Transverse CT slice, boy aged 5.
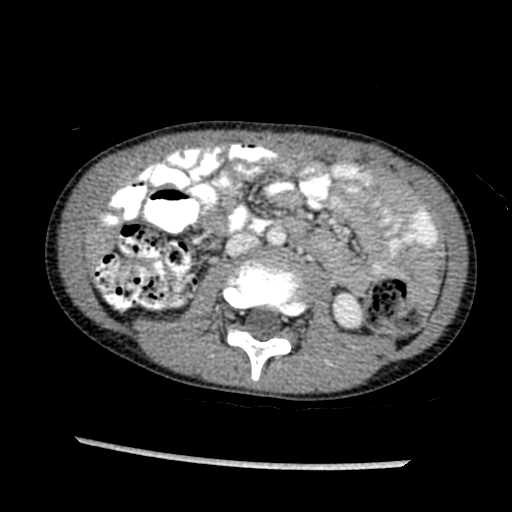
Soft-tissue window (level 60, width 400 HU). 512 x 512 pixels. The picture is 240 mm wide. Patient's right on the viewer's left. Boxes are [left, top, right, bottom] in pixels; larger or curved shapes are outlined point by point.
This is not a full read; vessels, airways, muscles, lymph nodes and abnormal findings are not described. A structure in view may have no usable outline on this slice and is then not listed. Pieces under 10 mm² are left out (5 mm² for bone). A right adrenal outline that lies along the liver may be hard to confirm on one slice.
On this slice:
[{"structure": "small intestine", "location": ["outline 218,142 256,142 319,158 360,160 399,174 426,205 445,248 443,270 429,295 418,297 412,292 409,280 395,274 378,278 363,292 355,291 292,246 288,242 288,232 278,223 272,223 262,233 238,230 214,251 204,239 170,233 144,215 119,223 108,223 100,218 99,207 104,198 123,177 140,165 167,151"]},
{"structure": "large intestine", "location": ["outline 139,218 149,220 170,235 197,238 209,247 210,254 199,283 187,303 174,308 141,307 120,312 94,288 85,259 86,233 98,220 115,224", "outline 387,276 404,277 408,282 409,291 428,306 429,310 425,321 417,331 381,336 372,331 365,322 362,315 363,299 378,280"]},
{"structure": "left kidney", "location": ["outline 341,292 345,292 353,296 357,300 361,308 362,322 356,328 342,327 336,322 334,318 332,313 332,302 333,299"]},
{"structure": "bones", "location": ["outline 261,259 272,259 296,274 297,286 285,303 301,303 304,306 302,311 295,315 289,315 266,303 240,308 234,307 227,301 223,292 229,280 239,275 244,264", "outline 236,330 247,332 255,340 260,342 265,342 275,337 286,339 290,344 290,350 285,354 269,356 264,361 261,367 259,377 254,380 251,377 251,362 246,351 239,346 231,345 227,340 229,332"]},
{"structure": "skin surface", "location": ["outline 207,120 306,124 357,132 387,142 437,172 463,206 471,226 477,262 473,301 465,322 451,343 419,370 381,389 348,399 298,402 185,385 120,357 81,331 56,300 46,272 46,232 60,193 86,162 115,144 158,128"]}]